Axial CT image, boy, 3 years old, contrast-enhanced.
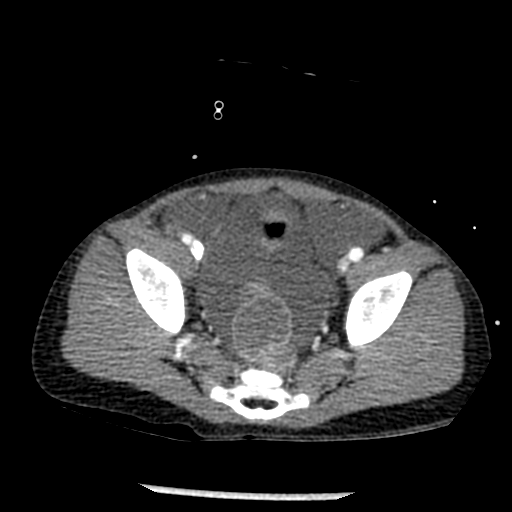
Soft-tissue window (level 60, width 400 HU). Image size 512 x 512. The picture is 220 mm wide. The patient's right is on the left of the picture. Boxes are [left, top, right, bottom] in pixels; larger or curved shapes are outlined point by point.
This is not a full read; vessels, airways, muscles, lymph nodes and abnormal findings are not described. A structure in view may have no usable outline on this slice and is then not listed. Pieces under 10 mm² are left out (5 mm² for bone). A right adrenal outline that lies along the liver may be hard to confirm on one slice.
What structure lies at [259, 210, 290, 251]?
Urinary bladder.
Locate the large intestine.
Outline 249,282 265,284 285,302 291,317 289,339 270,347 255,360 242,357 236,350 232,338 232,320 238,308 247,299 244,288; 6.2 cm².
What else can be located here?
- Rectum: [260, 344, 296, 369]; 1.3 cm²
- Bones: outline 135,248 162,262 174,272 180,281 184,300 184,319 181,327 175,333 160,327 138,301 126,263 128,252; outline 250,369 263,370 275,374 281,380 279,387 291,397 305,394 309,400 307,406 290,409 270,419 251,419 239,414 229,405 217,401 210,396 215,386 230,390 244,385 241,374 with a hole 250,395 260,395 274,399 278,402 278,405 270,410 246,408 239,400 242,397; outline 401,271 409,274 411,284 396,317 378,337 363,344 362,347 353,346 348,339 346,320 349,305 355,293 369,281
- Skin surface: outline 238,167 304,170 353,185 387,205 428,236 462,270 483,309 489,352 475,386 448,421 416,433 361,440 210,440 179,427 151,424 66,403 50,395 40,385 32,366 36,325 58,271 76,246 110,217 170,185 206,172